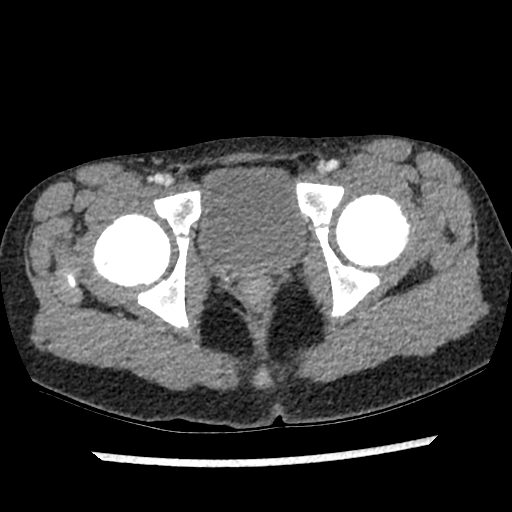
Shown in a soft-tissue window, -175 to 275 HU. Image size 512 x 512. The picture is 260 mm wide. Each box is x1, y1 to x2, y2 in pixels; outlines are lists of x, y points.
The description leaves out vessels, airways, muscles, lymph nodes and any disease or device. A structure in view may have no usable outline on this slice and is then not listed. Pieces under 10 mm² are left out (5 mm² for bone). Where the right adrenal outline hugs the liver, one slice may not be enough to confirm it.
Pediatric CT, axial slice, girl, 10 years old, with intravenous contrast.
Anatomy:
Right femoral head: x1=67 y1=275 x2=74 y2=286; outline [127, 215, 138, 215, 152, 221, 162, 230, 169, 245, 167, 263, 163, 271, 152, 281, 140, 285, 123, 285, 112, 281, 99, 272, 94, 262, 95, 249, 103, 232, 109, 225]; 11.0 cm². Urinary bladder at outline [236, 168, 276, 168, 290, 177, 297, 209, 305, 226, 303, 247, 294, 262, 286, 265, 249, 263, 218, 266, 203, 254, 200, 229, 204, 184, 214, 172]; 23.7 cm². Uterus and cervix at x1=231 y1=265 x2=283 y2=278; 1.3 cm². Rectum at x1=238 y1=276 x2=272 y2=313; 2.4 cm². Left femoral head: outline [369, 194, 379, 194, 394, 201, 403, 211, 408, 226, 408, 237, 403, 249, 389, 262, 376, 267, 352, 261, 344, 254, 337, 241, 338, 222, 346, 207, 355, 199]; 10.6 cm². The other bones are at outline [196, 190, 200, 193, 201, 211, 199, 217, 189, 226, 184, 276, 184, 305, 188, 325, 177, 327, 139, 304, 137, 296, 162, 280, 166, 280, 174, 270, 179, 257, 176, 236, 168, 221, 156, 212, 154, 201]; outline [300, 182, 343, 188, 343, 195, 332, 210, 330, 221, 326, 225, 328, 227, 327, 242, 344, 266, 374, 273, 379, 279, 379, 283, 343, 315, 333, 316, 331, 314, 333, 299, 328, 267, 312, 219, 302, 213, 298, 204, 296, 185]. Skin surface at outline [371, 134, 422, 140, 456, 154, 481, 182, 510, 237, 510, 300, 493, 349, 476, 373, 432, 395, 375, 415, 323, 425, 280, 424, 252, 431, 181, 421, 129, 419, 64, 397, 33, 378, 22, 358, 1, 300, 0, 241, 1, 229, 20, 201, 37, 184, 58, 172, 100, 158, 166, 150, 212, 140, 249, 136].